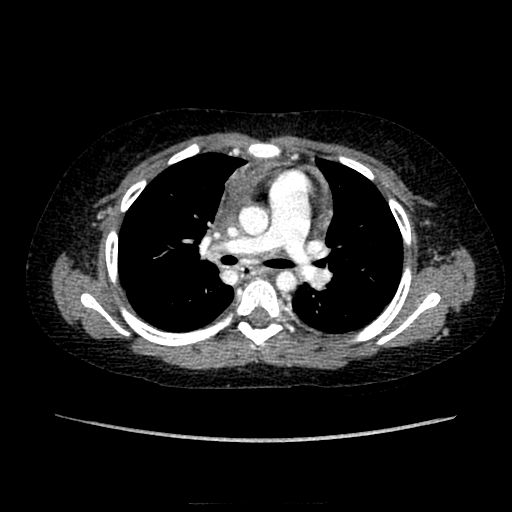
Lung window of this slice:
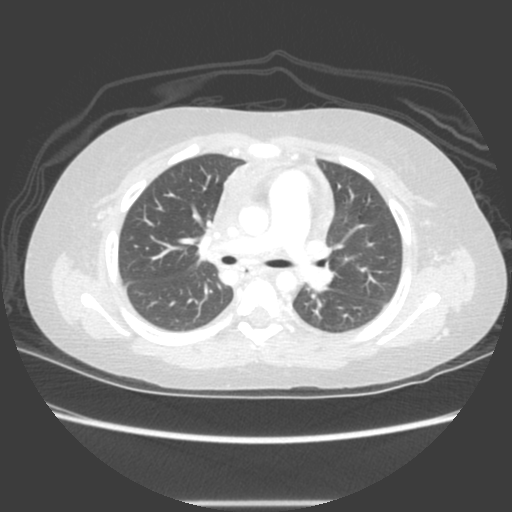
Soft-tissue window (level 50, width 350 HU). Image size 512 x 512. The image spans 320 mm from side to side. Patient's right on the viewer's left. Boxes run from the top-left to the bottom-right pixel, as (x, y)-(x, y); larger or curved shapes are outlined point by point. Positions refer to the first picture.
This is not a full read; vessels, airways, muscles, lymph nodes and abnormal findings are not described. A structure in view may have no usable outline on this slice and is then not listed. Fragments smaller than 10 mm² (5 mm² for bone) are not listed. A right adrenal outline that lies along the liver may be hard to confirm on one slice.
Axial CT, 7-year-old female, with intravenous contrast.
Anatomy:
- Vertebral canal: (249, 309)-(268, 326)
- Right lung: outline (207, 153) (224, 154) (243, 161) (224, 182) (213, 219) (206, 223) (205, 232) (197, 244) (199, 258) (216, 267) (220, 280) (233, 290) (233, 297) (205, 325) (187, 331) (170, 331) (144, 319) (128, 299) (118, 271) (120, 229) (127, 211) (154, 178) (178, 162) with a hole (187, 237) (195, 241) (184, 244) (181, 241); (223, 256)-(235, 263)
- Left lung: (268, 259)-(290, 267); outline (318, 159) (346, 166) (369, 180) (386, 202) (401, 236) (401, 273) (392, 297) (373, 319) (341, 333) (309, 325) (292, 306) (302, 286) (307, 285) (320, 292) (327, 288) (333, 276) (327, 264) (322, 267) (317, 264) (332, 250) (326, 243) (326, 234) (334, 215) (332, 190) (316, 162)
- Esophagus: (238, 265)-(259, 278)
- Bone: outline (84, 293) (89, 294) (102, 309) (128, 334) (125, 335) (119, 332) (96, 309) (85, 306) (81, 301) (81, 296); (105, 233)-(117, 280); outline (140, 181) (144, 181) (146, 183) (146, 188) (134, 199) (126, 209) (123, 210) (121, 208) (121, 204) (126, 192) (132, 186); outline (124, 312) (127, 312) (136, 319) (158, 331) (178, 334) (205, 330) (215, 326) (220, 322) (223, 322) (227, 318) (230, 319) (226, 325) (203, 339) (183, 345) (165, 345) (150, 341) (139, 334) (127, 322) (124, 316); (169, 144)-(198, 163); (237, 279)-(279, 317); outline (241, 322) (245, 322) (252, 329) (265, 329) (272, 324) (281, 326) (281, 329) (264, 340) (262, 343) (263, 344) (257, 344) (238, 328); (249, 144)-(278, 157); outline (342, 157) (349, 160) (353, 160) (366, 167) (371, 172) (373, 177) (369, 178) (356, 169) (343, 163) (340, 160) (340, 158); outline (406, 271) (409, 273) (410, 283) (405, 299) (399, 311) (379, 333) (366, 340) (359, 339) (366, 328) (374, 322) (391, 303); outline (433, 292) (440, 297) (439, 301) (434, 306) (422, 311) (405, 328) (387, 341) (382, 344) (378, 343) (378, 341) (382, 337) (396, 330) (419, 307) (427, 296); outline (391, 200) (397, 203) (406, 215) (410, 227) (410, 240) (408, 242) (403, 236) (396, 218) (390, 208)
- Body surface (skin): outline (174, 108) (242, 112) (353, 110) (385, 118) (424, 138) (462, 177) (499, 250) (505, 290) (492, 324) (468, 348) (426, 371) (388, 383) (347, 388) (174, 389) (104, 371) (64, 351) (36, 321) (26, 293) (26, 260) (40, 216) (62, 175) (95, 140) (125, 122)